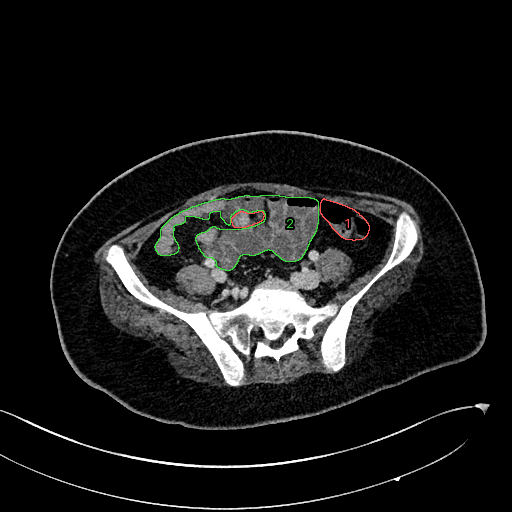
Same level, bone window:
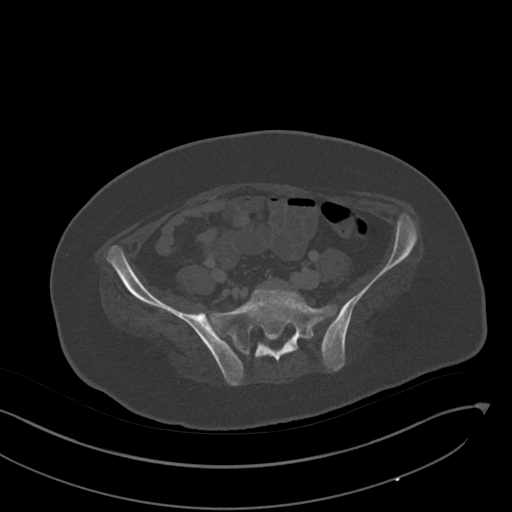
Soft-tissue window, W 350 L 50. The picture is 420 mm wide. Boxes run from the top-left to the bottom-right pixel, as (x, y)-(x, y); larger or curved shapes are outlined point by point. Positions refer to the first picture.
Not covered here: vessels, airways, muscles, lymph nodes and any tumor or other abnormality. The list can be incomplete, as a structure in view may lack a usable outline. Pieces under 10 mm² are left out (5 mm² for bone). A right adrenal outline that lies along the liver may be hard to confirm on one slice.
Pediatric CT, axial slice, 15-year-old boy, with contrast.
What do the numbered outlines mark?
1: large bowel
2: small bowel
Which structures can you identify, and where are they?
[{"structure": "small bowel", "location": ["outline (244, 195) (310, 197) (318, 201) (317, 228) (300, 259) (285, 261) (268, 249) (255, 255) (243, 254) (232, 269) (225, 270) (217, 267) (216, 262) (204, 256) (198, 248) (197, 234) (212, 226) (220, 229) (254, 226) (264, 220) (262, 210) (248, 212) (240, 209) (231, 215) (229, 225) (220, 217) (219, 211) (211, 212) (208, 219) (186, 216) (183, 223) (173, 227) (178, 251) (160, 255) (155, 250) (161, 227) (174, 215) (204, 202)"], "area": "area 49.0 cm²"},
{"structure": "large bowel", "location": ["outline (240, 211) (247, 213) (262, 211) (264, 216) (261, 221) (252, 225) (245, 227) (234, 227) (232, 225) (231, 218)", "outline (323, 198) (345, 205) (358, 212) (369, 225) (367, 235) (362, 239) (355, 240) (345, 239) (341, 237) (320, 213) (320, 202)"], "area": "area 11.8 cm²"},
{"structure": "bone", "location": ["outline (113, 246) (122, 251) (137, 278) (154, 297) (184, 313) (203, 312) (210, 323) (211, 314) (242, 306) (257, 289) (295, 292) (311, 308) (329, 306) (334, 313) (321, 313) (319, 315) (324, 317) (311, 327) (313, 335) (299, 337) (297, 348) (277, 360) (270, 355) (256, 357) (258, 343) (278, 350) (296, 331) (291, 322) (286, 323) (274, 339) (269, 339) (260, 325) (252, 327) (248, 332) (252, 343) (248, 353) (234, 345) (231, 336) (225, 337) (223, 340) (243, 368) (242, 382) (233, 385) (224, 377) (207, 346) (187, 322) (138, 299) (127, 289) (107, 259)", "outline (401, 216) (407, 216) (411, 221) (415, 229) (416, 240) (409, 253) (401, 261) (379, 276) (354, 304) (345, 333) (343, 364) (335, 370) (329, 368) (323, 361) (324, 357) (321, 349) (324, 335) (342, 306) (361, 291) (387, 264) (393, 251) (397, 223)"]},
{"structure": "body surface (skin)", "location": ["outline (264, 130) (307, 132) (362, 144) (405, 162) (428, 178) (455, 210) (473, 249) (485, 298) (483, 343) (463, 361) (428, 371) (311, 417) (242, 429) (196, 429) (136, 413) (85, 382) (64, 354) (50, 293) (52, 263) (58, 244) (82, 207) (106, 184) (137, 164) (199, 140)"]}]